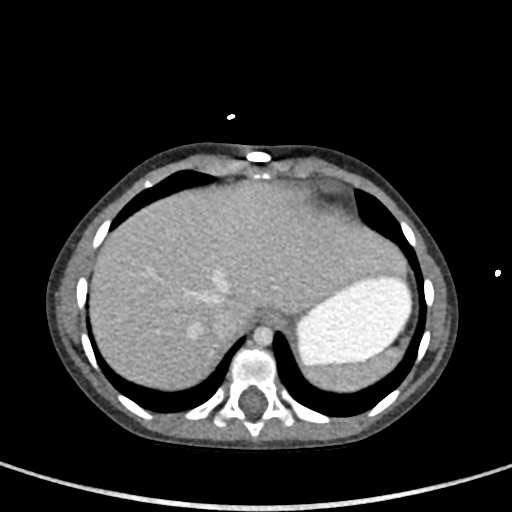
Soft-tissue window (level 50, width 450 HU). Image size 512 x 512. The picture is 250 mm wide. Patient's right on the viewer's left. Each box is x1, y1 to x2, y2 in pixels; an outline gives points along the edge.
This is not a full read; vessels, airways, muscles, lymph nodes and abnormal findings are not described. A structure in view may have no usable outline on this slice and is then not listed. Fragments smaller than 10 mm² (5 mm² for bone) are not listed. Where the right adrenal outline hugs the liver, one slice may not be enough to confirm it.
Axial CT, girl, 5 years old, contrast given.
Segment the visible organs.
[{"structure": "spinal canal", "location": ["x1=239 y1=386 x2=267 y2=417"]},
{"structure": "right lung", "location": ["outline [227, 354, 229, 354, 227, 368, 221, 382, 212, 395, 198, 405, 176, 411, 155, 411, 137, 403, 112, 383, 103, 371, 101, 364, 104, 362, 116, 376, 130, 384, 164, 394, 174, 394, 176, 392, 191, 390, 206, 381, 216, 371]", "outline [184, 170, 207, 175, 211, 178, 211, 180, 204, 183, 195, 183, 188, 187, 178, 189, 161, 197, 158, 197, 142, 205, 117, 224, 114, 224, 116, 217, 125, 206, 141, 192, 152, 188, 169, 176]"]},
{"structure": "left lung", "location": ["outline [421, 314, 423, 318, 421, 336, 409, 370, 396, 387, 364, 411, 353, 415, 328, 415, 312, 409, 292, 396, 278, 373, 274, 337, 279, 333, 285, 339, 302, 377, 316, 389, 331, 394, 346, 395, 365, 390, 393, 372, 404, 359, 420, 322]", "outline [358, 190, 379, 201, 399, 225, 403, 236, 411, 247, 417, 260, 420, 274, 419, 286, 416, 273, 401, 247, 396, 242, 371, 227, 362, 218, 356, 198, 356, 192]"]},
{"structure": "heart", "location": ["outline [274, 178, 292, 181, 328, 178, 340, 182, 353, 194, 356, 217, 337, 224, 320, 223, 290, 204, 274, 185]"]},
{"structure": "esophagus", "location": ["x1=257 y1=307 x2=280 y2=325"]},
{"structure": "liver", "location": ["outline [242, 180, 269, 183, 292, 208, 320, 225, 337, 226, 358, 221, 398, 248, 405, 261, 405, 277, 385, 271, 363, 275, 291, 314, 274, 305, 258, 307, 248, 328, 228, 346, 211, 370, 191, 385, 164, 389, 125, 377, 106, 360, 92, 329, 91, 280, 105, 240, 128, 218, 168, 196]"]},
{"structure": "spleen", "location": ["outline [401, 342, 404, 342, 405, 346, 398, 361, 381, 377, 352, 391, 327, 389, 312, 382, 305, 374, 306, 365, 364, 362, 392, 347, 396, 347]"]},
{"structure": "stomach", "location": ["outline [382, 273, 400, 277, 412, 299, 409, 317, 393, 341, 365, 360, 303, 363, 292, 334, 292, 317, 352, 282]"]},
{"structure": "skeleton", "location": ["x1=76 y1=279 x2=87 y2=305", "x1=82 y1=336 x2=94 y2=363", "x1=94 y1=222 x2=108 y2=245", "x1=120 y1=397 x2=149 y2=418", "x1=187 y1=391 x2=223 y2=419", "outline [241, 352, 265, 353, 272, 360, 274, 365, 273, 383, 275, 392, 280, 403, 292, 419, 289, 425, 279, 417, 264, 417, 268, 401, 265, 394, 254, 384, 248, 385, 239, 395, 237, 404, 243, 414, 241, 418, 231, 417, 223, 427, 218, 427, 214, 423, 214, 418, 224, 408, 229, 399, 230, 387, 233, 381, 232, 369, 234, 361]", "x1=246 y1=423 x2=262 y2=435", "outline [284, 392, 294, 402, 324, 416, 326, 418, 326, 421, 323, 423, 319, 423, 308, 421, 300, 417, 295, 411, 291, 402, 283, 396]", "x1=372 y1=392 x2=397 y2=414", "x1=402 y1=224 x2=415 y2=243", "x1=419 y1=334 x2=429 y2=356", "x1=424 y1=281 x2=433 y2=303"]},
{"structure": "outer skin contour", "location": ["outline [203, 142, 308, 145, 347, 154, 377, 172, 431, 235, 455, 288, 455, 341, 445, 367, 431, 388, 383, 429, 361, 441, 288, 448, 225, 448, 146, 439, 106, 415, 82, 391, 64, 366, 48, 326, 46, 292, 50, 273, 66, 240, 87, 212, 139, 164, 166, 150]"]}]